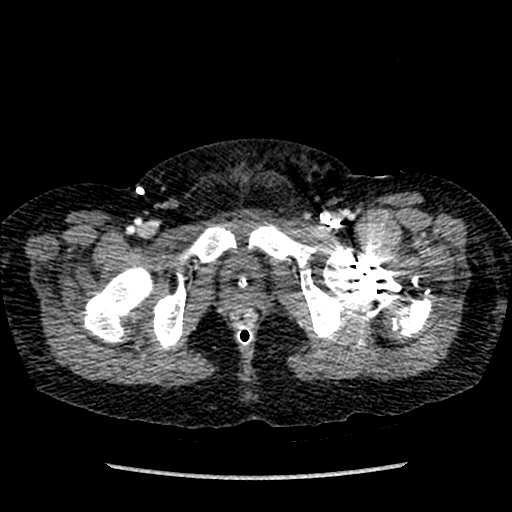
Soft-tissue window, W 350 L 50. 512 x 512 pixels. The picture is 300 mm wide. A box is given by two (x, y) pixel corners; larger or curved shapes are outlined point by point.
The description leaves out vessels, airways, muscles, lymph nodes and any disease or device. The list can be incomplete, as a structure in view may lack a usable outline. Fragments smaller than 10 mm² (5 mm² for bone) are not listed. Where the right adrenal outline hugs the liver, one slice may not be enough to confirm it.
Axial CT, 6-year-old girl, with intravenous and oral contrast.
Anatomy:
| Structure | Location |
|---|---|
| Urinary bladder | outline (237, 251) (253, 253) (260, 259) (266, 270) (266, 283) (263, 290) (258, 295) (249, 298) (240, 298) (227, 293) (220, 286) (218, 280) (218, 268) (229, 254) |
| Right proximal femur | outline (128, 269) (147, 272) (150, 288) (146, 295) (120, 318) (119, 324) (123, 331) (123, 337) (118, 342) (109, 343) (96, 336) (86, 325) (84, 317) (86, 305) (114, 278) |
| Left proximal femur | outline (345, 247) (369, 252) (397, 282) (428, 298) (430, 312) (417, 331) (409, 335) (397, 333) (387, 326) (380, 312) (369, 317) (360, 301) (345, 299) (329, 288) (324, 277) (324, 266) (333, 252) |
| Other bones | outline (180, 285) (185, 291) (181, 334) (175, 343) (165, 347) (161, 344) (154, 330) (154, 308) (159, 301) (167, 296) (173, 295); outline (209, 228) (222, 228) (230, 232) (233, 235) (235, 244) (233, 246) (227, 247) (213, 259) (209, 261) (203, 261) (192, 251) (192, 247) (202, 234); outline (263, 226) (272, 226) (292, 241) (302, 246) (311, 248) (313, 251) (307, 257) (304, 265) (301, 266) (293, 255) (290, 254) (280, 259) (271, 255) (257, 245) (251, 245) (251, 234) (255, 230); outline (303, 270) (309, 271) (311, 281) (317, 288) (339, 303) (340, 325) (328, 337) (321, 337) (314, 330) (308, 304) (302, 290) |
| Outer skin contour | outline (242, 138) (280, 139) (311, 146) (330, 154) (352, 170) (370, 176) (420, 172) (444, 178) (474, 195) (510, 231) (510, 298) (491, 355) (480, 377) (470, 388) (450, 399) (401, 415) (359, 414) (334, 423) (303, 427) (278, 427) (252, 421) (223, 428) (186, 429) (97, 415) (62, 403) (36, 385) (20, 355) (1, 298) (1, 222) (19, 206) (48, 190) (79, 183) (132, 186) (155, 165) (176, 154) (205, 144) |